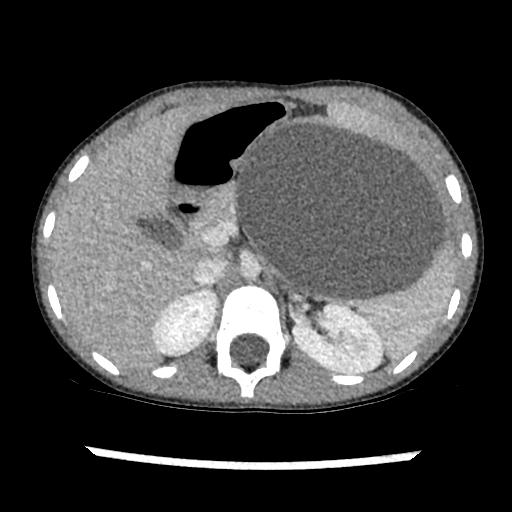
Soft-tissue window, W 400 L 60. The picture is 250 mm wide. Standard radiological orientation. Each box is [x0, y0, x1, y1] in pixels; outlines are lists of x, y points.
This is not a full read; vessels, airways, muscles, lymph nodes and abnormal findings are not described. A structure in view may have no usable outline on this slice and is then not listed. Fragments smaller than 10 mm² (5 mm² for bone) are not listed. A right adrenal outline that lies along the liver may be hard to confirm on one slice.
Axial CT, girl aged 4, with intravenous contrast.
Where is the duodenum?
Outline 175,195 202,197 201,210 208,225 196,235 188,236 179,223 167,214 166,204 169,199; 2.9 cm².
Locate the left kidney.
Outline 327,303 354,310 376,331 383,345 383,359 376,368 364,373 351,374 331,371 298,348 291,330 295,323 304,317 309,319 318,334 327,334 315,319 316,312; 10.9 cm².
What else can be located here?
- Spinal canal: outline 243,332 260,334 267,341 267,354 265,358 256,365 242,365 234,360 231,355 230,343 232,339 236,335
- Liver: outline 204,102 225,104 196,115 184,124 171,154 167,178 169,195 163,208 144,207 135,211 129,218 129,226 141,238 170,256 203,247 223,248 225,254 223,258 207,257 197,261 190,275 199,286 171,297 155,313 150,340 164,360 149,369 126,372 82,338 62,307 54,286 51,264 56,220 70,189 104,147 158,114; 56.0 cm²
- Gallbladder: outline 145,209 157,210 177,223 186,239 185,245 180,251 176,253 166,251 151,242 132,227 132,217 137,212; 3.8 cm²
- Spleen: outline 328,102 356,104 392,118 409,129 441,172 451,204 457,232 458,261 449,300 426,338 393,361 386,357 384,341 377,329 356,308 310,297 279,279 251,245 238,216 235,185 240,165 249,150 282,122 305,115 327,116; 92.2 cm²
- Stomach: outline 269,98 286,99 291,104 292,113 253,142 229,181 205,195 179,194 172,190 171,172 176,149 189,123 231,104; 15.7 cm²
- Pancreas: outline 225,185 231,185 233,188 233,201 236,211 236,217 229,221 211,223 207,220 204,214 202,203 205,197 212,191; 2.5 cm²
- Right kidney: outline 210,288 216,295 216,312 205,338 195,348 182,355 168,357 160,353 154,345 153,329 161,310 179,296; 7.6 cm²
- Bones: [43, 212, 55, 237]; [47, 285, 62, 318]; [69, 156, 88, 181]; [93, 352, 118, 374]; [153, 366, 176, 378]; outline 243,286 259,287 270,294 278,309 281,334 287,337 279,358 279,369 271,375 260,378 253,388 251,397 243,396 239,383 218,370 216,349 216,334 220,328 226,298 233,290 with a hole 246,332 264,337 269,343 270,350 266,365 251,374 232,367 229,355 231,340 236,335; [333, 375, 362, 384]; [393, 351, 416, 373]; [445, 175, 461, 202]; [447, 289, 460, 318]; [461, 233, 472, 257]
- Skin surface: outline 322,79 367,82 403,96 440,129 467,172 481,217 483,265 473,307 453,343 430,367 402,388 373,401 334,411 220,412 168,407 124,395 90,375 68,355 48,328 38,306 32,278 34,221 46,188 64,159 112,115 158,88 197,80 291,84